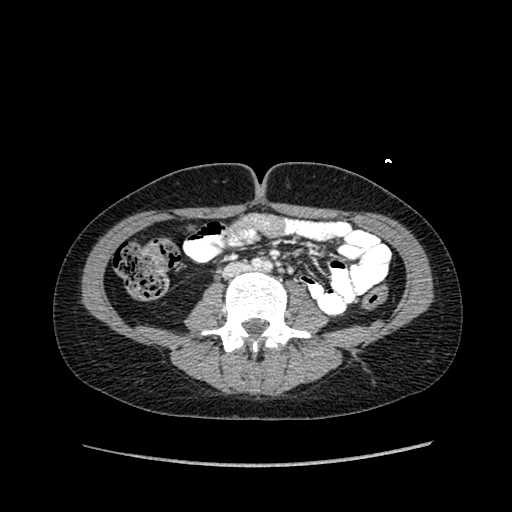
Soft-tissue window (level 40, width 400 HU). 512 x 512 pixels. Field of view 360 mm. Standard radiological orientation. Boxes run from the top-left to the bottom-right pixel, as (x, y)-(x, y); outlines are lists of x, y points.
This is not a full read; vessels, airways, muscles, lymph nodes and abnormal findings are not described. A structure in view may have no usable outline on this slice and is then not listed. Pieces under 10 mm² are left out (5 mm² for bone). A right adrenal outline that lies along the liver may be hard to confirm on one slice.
CT, axial slice, 13-year-old girl, IV and oral contrast given.
Outlined structures:
Large bowel: outline (157, 237) (166, 237) (176, 245) (181, 255) (180, 262) (167, 271) (169, 284) (164, 294) (149, 301) (138, 301) (130, 295) (112, 269) (112, 255) (116, 247) (124, 240) (132, 240) (142, 245); (186, 224)-(195, 231); outline (382, 284) (386, 284) (388, 286) (388, 294) (386, 300) (381, 305) (373, 309) (361, 308) (360, 303) (363, 297) (369, 291)
Small bowel: outline (251, 212) (309, 220) (340, 220) (352, 228) (368, 231) (390, 250) (387, 273) (341, 313) (332, 316) (322, 310) (298, 276) (307, 275) (330, 292) (329, 260) (336, 258) (348, 264) (356, 262) (354, 258) (348, 259) (337, 253) (337, 248) (344, 242) (342, 236) (315, 241) (296, 233) (275, 238) (259, 233) (253, 243) (230, 247) (203, 263) (193, 261) (185, 254) (185, 238) (206, 222) (218, 220) (227, 225) (238, 216)
Bone: outline (262, 272) (277, 280) (285, 292) (284, 323) (292, 329) (306, 331) (309, 336) (290, 337) (283, 344) (277, 342) (276, 347) (268, 347) (266, 345) (268, 337) (262, 334) (269, 322) (260, 317) (252, 317) (241, 323) (247, 334) (241, 337) (243, 343) (228, 352) (219, 334) (202, 332) (216, 330) (225, 325) (228, 317) (225, 308) (226, 293) (230, 283) (238, 276)
Body surface (skin): outline (218, 162) (242, 164) (258, 174) (286, 162) (337, 166) (381, 186) (419, 213) (443, 242) (455, 268) (461, 293) (461, 336) (445, 372) (424, 390) (376, 409) (325, 419) (278, 421) (161, 415) (122, 403) (80, 380) (60, 353) (52, 317) (56, 281) (71, 245) (97, 215) (131, 192) (176, 170)